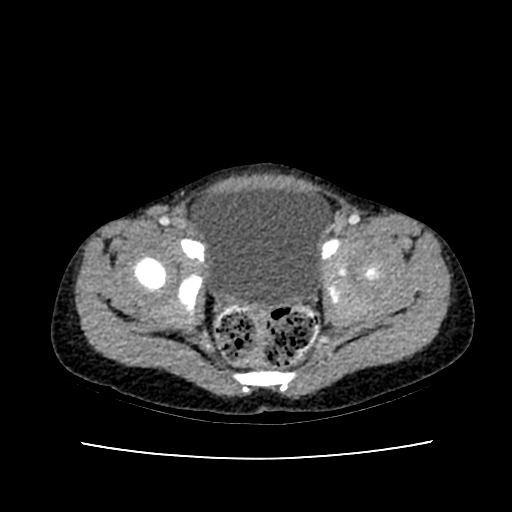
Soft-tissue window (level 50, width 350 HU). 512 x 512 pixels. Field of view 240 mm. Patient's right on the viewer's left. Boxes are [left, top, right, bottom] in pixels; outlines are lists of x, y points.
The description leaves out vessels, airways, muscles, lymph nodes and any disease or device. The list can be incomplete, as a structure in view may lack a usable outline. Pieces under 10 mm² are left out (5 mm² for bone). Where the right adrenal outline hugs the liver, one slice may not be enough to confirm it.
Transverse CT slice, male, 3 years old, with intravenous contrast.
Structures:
| Organ or tissue | Where |
|---|---|
| Right proximal femur | [134, 258, 166, 288]; 1.7 cm² |
| Urinary bladder | outline 262,186 308,190 322,196 329,206 331,221 316,250 317,291 309,300 250,305 217,297 211,290 210,247 203,231 191,218 190,207 197,199 215,191; 29.3 cm² |
| Rectum | outline 290,303 312,305 321,320 320,333 302,363 286,369 248,369 232,367 224,360 211,331 215,315 224,306 267,307; 13.7 cm² |
| Left proximal femur | [364, 266, 380, 281] |
| Other bones | [179, 275, 201, 310]; [181, 239, 203, 261]; [235, 371, 294, 390]; [243, 386, 248, 391]; [322, 240, 338, 258]; [329, 288, 337, 301] |
| Skin surface | outline 262,162 283,164 317,175 354,194 402,212 437,233 459,262 472,297 473,330 463,353 446,368 415,384 357,405 315,413 228,416 185,411 141,401 71,373 54,350 51,320 62,276 80,245 104,224 207,174 |